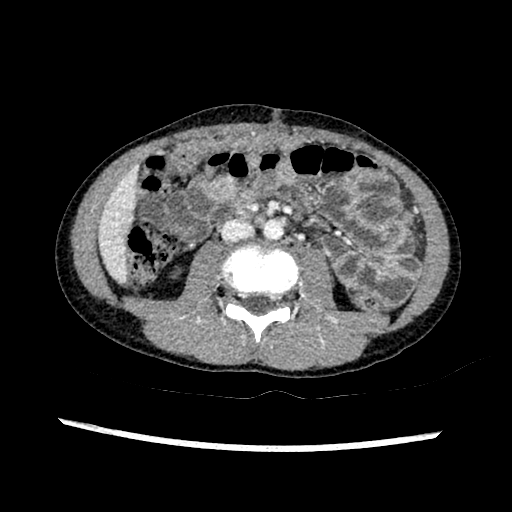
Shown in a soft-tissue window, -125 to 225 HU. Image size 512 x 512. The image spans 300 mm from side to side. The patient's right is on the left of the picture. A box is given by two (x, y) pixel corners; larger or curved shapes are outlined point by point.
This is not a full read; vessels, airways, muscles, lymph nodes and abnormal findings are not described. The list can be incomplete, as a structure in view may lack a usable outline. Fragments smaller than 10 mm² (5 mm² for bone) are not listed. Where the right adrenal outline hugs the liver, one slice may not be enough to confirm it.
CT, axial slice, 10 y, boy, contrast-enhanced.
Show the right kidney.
At (170, 265)-(182, 278).
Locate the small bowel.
Outline (311, 143) (365, 154) (384, 164) (396, 180) (401, 203) (413, 216) (410, 227) (415, 242) (413, 252) (421, 264) (410, 295) (397, 307) (393, 308) (373, 289) (350, 289) (341, 281) (320, 239) (323, 234) (329, 234) (352, 250) (357, 250) (358, 246) (315, 210) (304, 213) (278, 197) (256, 199) (229, 217) (211, 221) (210, 234) (195, 242) (184, 241) (178, 234) (138, 212) (139, 203) (143, 200) (165, 201) (173, 191) (183, 190) (189, 180) (204, 170) (204, 163) (212, 154) (286, 154).
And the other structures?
Liver: outline (136, 165) (138, 170) (134, 186) (132, 213) (123, 237) (126, 280) (124, 283) (120, 283) (111, 275) (103, 261) (98, 239) (99, 228) (104, 208) (111, 194) (125, 175)
Large bowel: outline (140, 218) (145, 218) (178, 236) (181, 242) (176, 253) (161, 268) (156, 278) (149, 285) (135, 289) (127, 283) (125, 237) (130, 226); outline (265, 131) (299, 133) (305, 136) (305, 140) (285, 152) (217, 151) (207, 155) (189, 174) (172, 176) (169, 180) (171, 190) (164, 197) (136, 195) (136, 186) (142, 174) (144, 160) (151, 153) (167, 152) (193, 139) (216, 140) (230, 134) (257, 134); outline (367, 290) (373, 291) (380, 295) (387, 301) (390, 305) (390, 308) (385, 311) (364, 311) (357, 307) (353, 301) (354, 296) (360, 292)
Bone: outline (247, 248) (255, 248) (263, 255) (275, 250) (288, 254) (297, 267) (295, 282) (280, 292) (241, 291) (235, 287) (232, 282) (232, 274) (224, 269) (224, 265) (236, 251); outline (229, 304) (239, 306) (255, 316) (262, 316) (279, 308) (287, 308) (289, 310) (289, 318) (285, 321) (272, 321) (262, 330) (259, 338) (257, 339) (253, 330) (243, 320) (232, 318) (226, 313) (226, 307)
Body surface (skin): outline (228, 104) (306, 110) (340, 118) (392, 147) (433, 184) (455, 224) (460, 272) (449, 306) (427, 334) (393, 357) (356, 371) (325, 377) (292, 378) (252, 371) (205, 371) (169, 363) (113, 341) (78, 314) (60, 285) (55, 250) (60, 223) (80, 185) (107, 157) (133, 140) (200, 110)